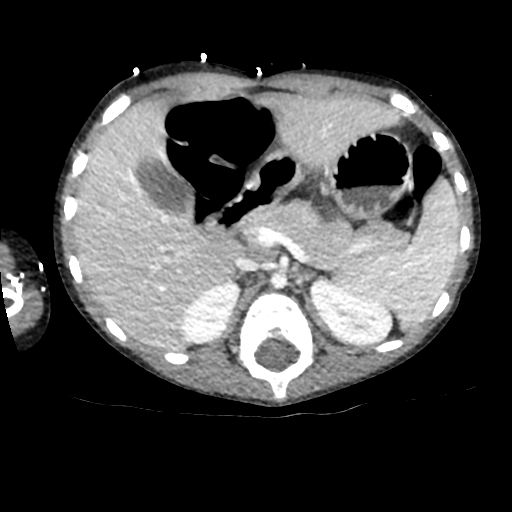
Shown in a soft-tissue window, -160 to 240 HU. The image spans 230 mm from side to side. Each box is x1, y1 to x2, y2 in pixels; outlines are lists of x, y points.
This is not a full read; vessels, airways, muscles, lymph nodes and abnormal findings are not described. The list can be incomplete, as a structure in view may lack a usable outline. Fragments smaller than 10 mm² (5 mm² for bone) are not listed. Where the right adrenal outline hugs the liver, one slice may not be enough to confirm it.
Transverse CT slice, 5 y, boy, contrast-enhanced.
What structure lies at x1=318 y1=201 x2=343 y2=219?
Small intestine.
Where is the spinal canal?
Outline [271, 340, 280, 340, 287, 342, 292, 345, 295, 349, 295, 359, 293, 363, 287, 368, 279, 371, 271, 371, 265, 369, 258, 363, 256, 358, 258, 349, 264, 343].
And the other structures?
Liver: outline [161, 97, 170, 98, 161, 121, 165, 156, 156, 152, 138, 155, 132, 163, 133, 182, 140, 193, 163, 212, 186, 218, 195, 228, 233, 238, 245, 251, 235, 258, 235, 271, 229, 280, 202, 292, 186, 307, 180, 331, 188, 345, 182, 348, 145, 343, 120, 327, 94, 293, 84, 273, 76, 242, 76, 212, 81, 183, 95, 144, 127, 109]; outline [261, 95, 316, 101, 360, 98, 397, 114, 403, 124, 360, 134, 350, 140, 328, 165, 312, 168, 283, 147, 274, 111, 255, 99]; 55.3 cm²
Gallbladder: outline [144, 154, 155, 154, 161, 157, 183, 180, 191, 197, 190, 213, 187, 215, 169, 213, 154, 204, 140, 190, 134, 179, 133, 167, 137, 158]; 4.8 cm²
Spleen: outline [441, 178, 449, 184, 455, 200, 455, 257, 428, 313, 418, 323, 402, 329, 390, 309, 341, 287, 334, 281, 334, 272, 339, 266, 360, 258, 401, 253, 415, 233, 427, 195]; 16.8 cm²
Stomach: outline [378, 132, 390, 134, 406, 146, 411, 160, 407, 183, 401, 196, 387, 210, 368, 218, 353, 218, 342, 211, 334, 198, 330, 186, 331, 171, 340, 153, 351, 142, 360, 136]; 10.9 cm²
Pancreas: outline [294, 199, 309, 202, 325, 220, 346, 221, 353, 230, 370, 220, 381, 218, 408, 232, 409, 238, 400, 251, 357, 257, 331, 269, 318, 269, 306, 264, 303, 251, 295, 243, 267, 227, 257, 231, 258, 246, 250, 246, 245, 242, 241, 229, 252, 214]; 12.3 cm²
Duodenum: outline [280, 151, 291, 153, 299, 161, 301, 176, 296, 185, 280, 201, 255, 210, 234, 229, 221, 231, 214, 228, 211, 225, 213, 217, 240, 194, 257, 165, 269, 155]; 6.5 cm²
Large intestine: outline [227, 96, 242, 96, 269, 108, 275, 120, 276, 139, 248, 168, 239, 192, 197, 226, 191, 219, 194, 210, 192, 191, 166, 156, 163, 119, 168, 108, 178, 102]; outline [419, 145, 429, 145, 435, 148, 442, 157, 442, 166, 434, 183, 424, 195, 416, 201, 413, 198, 412, 191, 412, 160, 414, 149]; 21.8 cm²
Right adrenal gland: x1=234 y1=271 x2=244 y2=279
Left adrenal gland: x1=303 y1=269 x2=316 y2=281
Right and left kidneys: outline [228, 282, 235, 282, 239, 286, 239, 294, 223, 332, 210, 341, 202, 343, 187, 341, 182, 331, 182, 321, 191, 303, 212, 288]; outline [320, 276, 327, 278, 346, 292, 385, 308, 391, 316, 391, 325, 386, 336, 378, 341, 361, 345, 346, 343, 336, 337, 318, 314, 311, 298, 310, 288]; 11.7 cm²
Bones: x1=2 y1=287 x2=23 y2=316; x1=64 y1=197 x2=77 y2=219; x1=69 y1=256 x2=81 y2=282; x1=72 y1=153 x2=88 y2=176; x1=102 y1=96 x2=129 y2=124; x1=106 y1=318 x2=125 y2=340; x1=165 y1=352 x2=187 y2=364; outline [273, 293, 285, 296, 297, 305, 307, 322, 312, 343, 311, 363, 287, 383, 283, 397, 276, 397, 271, 384, 265, 379, 254, 377, 240, 358, 240, 334, 250, 307, 259, 297] with a hole [278, 335, 283, 335, 301, 352, 294, 364, 278, 373, 257, 364, 253, 356, 263, 339]; x1=377 y1=340 x2=402 y2=352; x1=391 y1=94 x2=414 y2=115; x1=432 y1=292 x2=449 y2=316; x1=433 y1=132 x2=450 y2=150; x1=454 y1=172 x2=466 y2=192; x1=460 y1=226 x2=470 y2=251
Skin surface: outline [192, 59, 210, 60, 246, 70, 255, 76, 298, 66, 329, 66, 378, 74, 408, 88, 447, 127, 459, 145, 475, 182, 480, 214, 479, 252, 473, 273, 452, 315, 423, 348, 398, 365, 354, 385, 294, 405, 262, 407, 201, 394, 154, 375, 109, 344, 59, 292, 53, 298, 41, 335, 31, 343, 23, 343, 15, 336, 1, 306, 1, 231, 22, 236, 46, 255, 51, 245, 54, 196, 60, 171, 72, 142, 92, 110, 128, 76, 153, 66]